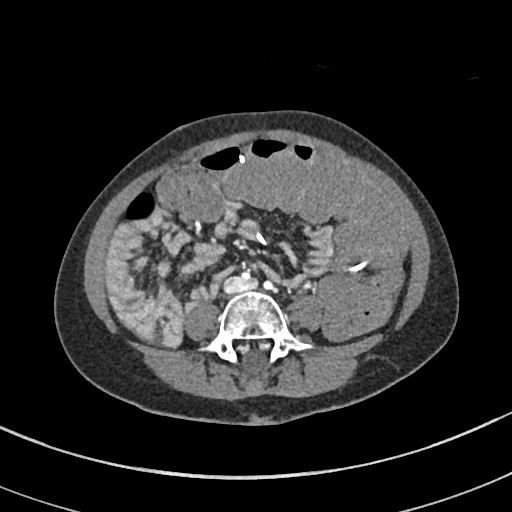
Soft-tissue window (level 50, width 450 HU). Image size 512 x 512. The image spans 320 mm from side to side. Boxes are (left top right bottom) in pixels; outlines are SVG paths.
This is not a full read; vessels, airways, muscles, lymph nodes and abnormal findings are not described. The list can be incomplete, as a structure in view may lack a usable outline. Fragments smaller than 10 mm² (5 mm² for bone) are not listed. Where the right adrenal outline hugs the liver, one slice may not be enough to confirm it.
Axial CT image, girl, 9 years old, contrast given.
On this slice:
Small intestine at outline M158 206L174 215L176 223L191 240L184 243L172 258L164 242L152 239L145 231L142 234L143 251L137 257L148 255L150 260L141 271L132 264L135 257L127 262L134 278V290L145 292L147 299L153 298L158 294L162 281L183 303L193 288L205 284L213 274L235 266L212 300L198 303L183 317V338L174 349L158 347L134 336L113 312L104 287L105 254L111 233L121 224L146 219Z; (157 259 171 277); (180 216 190 223); outline M197 243L222 244L226 247V251L216 262L209 267L196 273L181 275V269L192 260L194 246Z; outline M230 201L239 202L243 205L236 211L238 216L254 220L259 225L263 239L265 241L264 244L241 237L233 231L224 239H220L214 235V228L224 216L226 207Z; outline M304 226L333 227V253L329 260L327 270L323 275L314 276L298 288L291 289L274 284L261 270H254L250 266V262L261 260L284 280L299 274L310 255L311 249L310 244L302 231Z; (278 240 297 268); 48.2 cm². Large intestine at outline M257 138L291 140L340 156L367 176L396 208L408 240L404 278L391 316L380 328L339 342H331L323 335L324 308L317 285L328 274L336 252V221L332 217L325 223L315 224L294 212L263 210L229 199L218 219L202 222L164 207L154 195L153 210L148 216L126 219L125 211L131 201L143 192L153 194L157 180L170 168Z; 91.3 cm². The bones are at outline M247 291L269 296L284 316L289 333L299 342L308 344L310 347L303 349L291 347L285 355L271 361L270 355L275 344L272 337L233 338L231 346L236 355L234 362L220 357L216 351L206 349L219 333L221 323L219 318L229 302Z. Skin surface: outline M268 110H304L338 120L379 147L414 182L439 220L455 266L459 307L451 335L417 370L378 394L346 407L275 425L210 424L168 417L150 413L102 391L68 358L54 317L56 279L76 226L111 180L142 151L173 129L217 114Z.